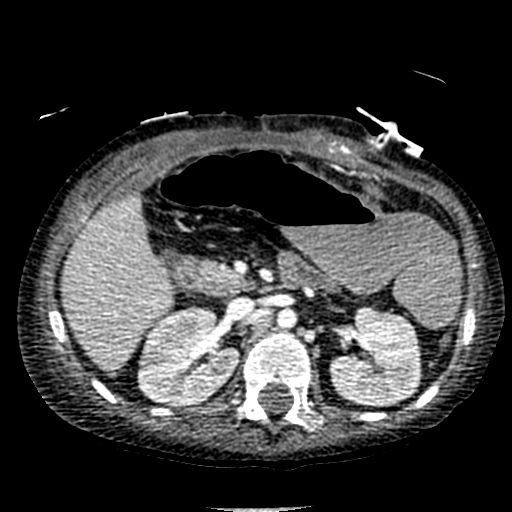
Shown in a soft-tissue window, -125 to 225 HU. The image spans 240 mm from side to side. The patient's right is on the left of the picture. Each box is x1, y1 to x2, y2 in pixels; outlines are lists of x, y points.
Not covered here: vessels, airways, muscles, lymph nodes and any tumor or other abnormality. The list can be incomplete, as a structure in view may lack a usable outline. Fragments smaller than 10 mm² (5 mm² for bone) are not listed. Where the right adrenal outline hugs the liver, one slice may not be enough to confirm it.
Pediatric CT, axial slice, boy, 4 years old, contrast-enhanced.
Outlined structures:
| Label | Position |
|---|---|
| Liver | outline [135, 190, 140, 195, 149, 245, 165, 266, 173, 301, 166, 312, 149, 324, 127, 362, 120, 369, 108, 372, 88, 359, 72, 331, 62, 300, 61, 276, 70, 246, 85, 223, 102, 208]; 29.1 cm² |
| Right kidney | outline [195, 307, 206, 308, 216, 317, 204, 343, 214, 349, 235, 348, 239, 353, 237, 363, 228, 379, 203, 401, 181, 406, 153, 401, 142, 393, 137, 379, 148, 334, 168, 315]; 15.6 cm² |
| Large intestine | outline [253, 148, 270, 149, 290, 161, 300, 162, 332, 182, 365, 196, 385, 212, 418, 212, 446, 229, 457, 244, 462, 264, 461, 299, 450, 323, 435, 330, 423, 326, 395, 300, 392, 282, 374, 293, 356, 295, 299, 252, 274, 223, 251, 211, 183, 207, 165, 200, 157, 192, 156, 187, 162, 177, 200, 156]; 51.9 cm² |
| Duodenum | x1=173 y1=255 x2=205 y2=293; 2.1 cm² |
| Pancreas | x1=204 y1=261 x2=243 y2=294; 2.1 cm² |
| Spinal canal | x1=260 y1=384 x2=291 y2=414 |
| Small intestine | outline [282, 250, 293, 251, 321, 272, 338, 282, 342, 287, 341, 293, 331, 294, 310, 284, 304, 284, 296, 290, 286, 289, 280, 281, 277, 268, 277, 255]; 3.6 cm² |
| Left kidney | outline [361, 307, 405, 318, 418, 341, 421, 362, 419, 384, 412, 394, 393, 405, 374, 406, 349, 401, 336, 392, 330, 381, 331, 359, 349, 354, 356, 347, 357, 333, 353, 322, 356, 311]; 14.9 cm² |
| Stomach | x1=363 y1=179 x2=385 y2=199 |
| Bones | x1=50 y1=311 x2=64 y2=341; x1=93 y1=381 x2=115 y2=402; x1=152 y1=408 x2=171 y2=415; outline [275, 334, 290, 335, 305, 350, 309, 368, 305, 398, 314, 412, 324, 416, 313, 429, 293, 423, 286, 418, 294, 402, 294, 396, 291, 388, 280, 381, 266, 382, 257, 394, 257, 402, 265, 413, 264, 419, 244, 417, 238, 423, 234, 416, 247, 399, 244, 374, 246, 360, 257, 344]; x1=361 y1=412 x2=385 y2=421; x1=416 y1=386 x2=437 y2=407; x1=464 y1=311 x2=474 y2=342 |
| Skin surface | outline [177, 112, 246, 116, 328, 114, 351, 118, 367, 125, 369, 134, 375, 139, 370, 139, 369, 143, 377, 149, 389, 139, 395, 139, 407, 153, 433, 162, 465, 191, 482, 216, 493, 241, 506, 303, 497, 338, 479, 379, 449, 415, 410, 437, 342, 455, 298, 461, 210, 461, 104, 439, 75, 427, 52, 409, 26, 367, 17, 334, 18, 289, 34, 234, 57, 191, 88, 156, 145, 120] |